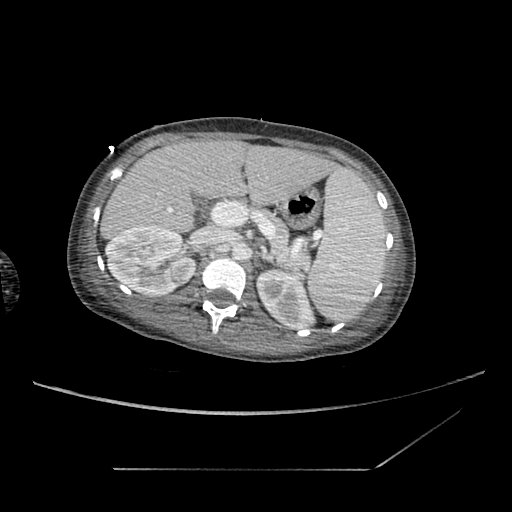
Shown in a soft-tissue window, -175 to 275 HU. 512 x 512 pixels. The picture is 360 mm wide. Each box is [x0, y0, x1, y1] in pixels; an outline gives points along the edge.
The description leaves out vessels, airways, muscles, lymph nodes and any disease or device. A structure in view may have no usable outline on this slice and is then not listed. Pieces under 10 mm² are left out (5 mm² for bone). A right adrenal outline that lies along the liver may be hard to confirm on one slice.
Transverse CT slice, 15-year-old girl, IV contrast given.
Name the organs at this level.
Liver, right kidney, spinal canal, pancreas, left kidney, left adrenal gland, stomach and spleen.
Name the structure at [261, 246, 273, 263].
Left adrenal gland.
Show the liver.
Outline 218,140 292,148 339,164 309,185 268,205 253,204 246,194 210,199 192,194 190,197 196,211 194,227 189,231 139,223 109,239 100,235 102,215 111,194 140,157 169,144; about 65.0 cm² on this slice.
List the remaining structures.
- Right kidney: outline 146,225 164,228 177,234 182,240 182,248 178,254 190,256 196,264 188,281 164,295 149,295 133,290 117,280 107,265 106,245 122,232; about 23.4 cm² on this slice
- Spinal canal: [210, 290, 233, 306]
- Pancreas: outline 251,206 267,210 283,222 287,229 288,243 290,249 293,252 307,252 309,258 309,266 306,272 285,268 280,266 276,262 271,247 271,242 275,235 275,227 268,218 262,215 254,214 250,208; about 6.4 cm² on this slice
- Left kidney: [257, 269, 314, 328]; about 12.0 cm² on this slice
- Stomach: [281, 187, 321, 230]; about 6.5 cm² on this slice
- Spleen: outline 341,166 357,175 373,194 383,219 385,247 381,274 364,306 350,319 335,321 322,315 312,302 307,278 323,233 326,182; about 42.5 cm² on this slice
- Skeleton: [94, 208, 99, 220]; [97, 256, 103, 269]; [111, 168, 121, 179]; [120, 285, 130, 294]; [202, 258, 245, 299]; outline 206,300 211,302 216,308 219,309 226,308 233,304 237,306 235,314 233,316 224,317 218,325 217,330 215,332 212,328 212,317 203,308 203,304; [298, 329, 309, 336]; [332, 323, 343, 332]; [374, 283, 382, 296]; [377, 192, 387, 208]; [386, 233, 393, 248]
- Outer skin contour: [1, 252, 18, 302]; outline 216,116 254,118 332,134 362,149 386,174 409,219 415,248 415,271 400,314 377,340 362,349 341,355 282,363 249,361 147,337 97,314 78,297 68,273 68,237 76,204 95,167 113,147 147,128